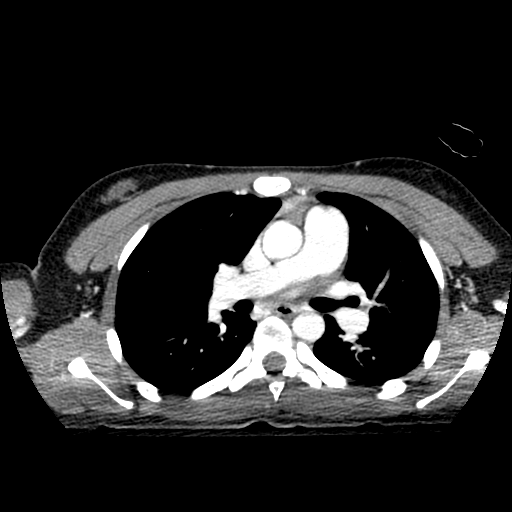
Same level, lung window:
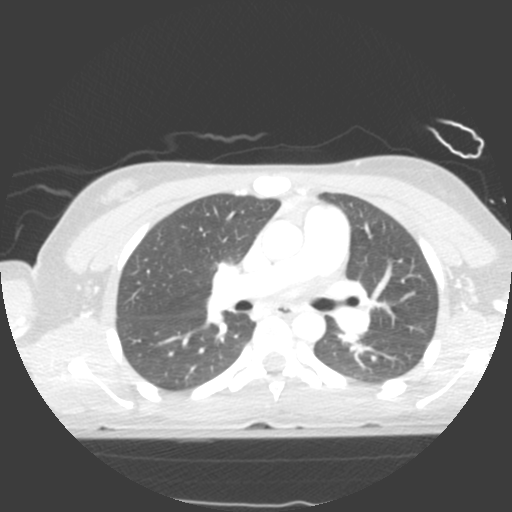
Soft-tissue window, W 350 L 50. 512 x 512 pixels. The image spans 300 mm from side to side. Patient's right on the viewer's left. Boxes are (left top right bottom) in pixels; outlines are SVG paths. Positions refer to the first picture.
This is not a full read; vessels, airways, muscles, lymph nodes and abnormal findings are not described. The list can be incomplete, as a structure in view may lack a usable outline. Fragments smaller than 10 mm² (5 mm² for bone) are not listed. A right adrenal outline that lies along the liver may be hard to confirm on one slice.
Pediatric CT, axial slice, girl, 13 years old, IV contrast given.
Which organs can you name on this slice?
Right breast, right lung, vertebral canal, esophagus, thymus, left lung and left breast.
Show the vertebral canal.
Outline M272 351L278 352L285 357V365L283 368L278 370H268L263 366V360L265 356Z.
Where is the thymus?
Outline M292 196H312L316 199L314 201L302 203L293 209L275 217V215L282 206L284 200Z.
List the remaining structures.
- Right breast: outline M120 177L136 178L140 189L139 193L135 197L124 203L110 206L101 204L99 202V198L102 192Z
- Right lung: outline M213 194L254 196L262 200L273 198L279 202L276 211L240 260L236 263L222 260L215 264L205 303V325L214 324L218 328L215 338L221 342L228 330L223 313H235V306L241 300L251 305L246 313L255 326L237 357L221 372L193 387L170 391L143 377L124 354L116 328L118 284L128 259L157 223L182 206Z
- Esophagus: (273 304 294 315)
- Left lung: outline M325 193L354 196L390 216L415 241L435 281L437 315L433 334L421 358L395 377L378 382L363 381L332 368L314 352V346L326 332L327 318H331L339 329L338 339L364 368L359 356L373 351L361 341L368 331L371 312L382 308L392 313L385 301L378 300L392 274V266H387L370 294L358 279L346 276L350 257V222L341 208L320 197Z
- Left breast: (435 184 449 198)
- Bone: outline M77 357L83 359L91 373L114 395L122 400L130 401L132 403V406L130 408H127L121 405L94 380L88 377L78 378L73 376L68 369V365L73 359Z; outline M110 329H112L116 333L119 340L121 350L120 361H118L112 355L107 343L106 333Z; outline M145 225H147V228L144 234L130 252L121 267L118 268V260L125 245L133 235L141 227Z; outline M138 382H146L152 385L156 389V393L159 397V400L152 401L144 397L138 389Z; outline M269 316H275L284 322L293 350L298 344L308 348L321 363L343 377L345 380L343 387H329L322 381L317 388L297 374L284 375L282 372L286 359L281 353L272 350L261 361L265 370L264 376L255 377L234 391L226 386L203 398L194 399L192 394L197 388L228 369L245 348L254 349L256 329L259 323Z; outline M264 176H278L286 178L289 181L290 185L286 190L275 195H264L254 188L255 180Z; (269 381 283 399); outline M395 379H400L402 381L405 385L404 390L391 398L383 399L379 397L378 394L382 391L383 385L389 380Z; outline M478 349L486 351L488 356V359L480 370L471 369L465 371L457 377L455 381L440 395L430 400L422 407L417 406V403L420 400L431 396L445 387L464 366L470 352L472 350Z; outline M421 240H423L430 246L439 262L444 282L443 287L440 286L424 255L420 244Z; outline M435 340L439 341V351L435 361L430 367L426 368L424 355L429 345Z
- Body surface (skin): outline M377 156L416 158L446 170L474 194L510 235V289L493 352L468 399L444 427L69 428L48 406L16 346L1 289L0 267L5 262H34L64 213L85 188L115 170L137 164L314 166Z